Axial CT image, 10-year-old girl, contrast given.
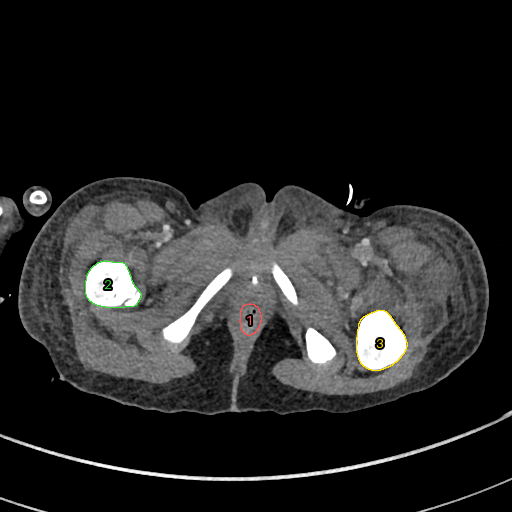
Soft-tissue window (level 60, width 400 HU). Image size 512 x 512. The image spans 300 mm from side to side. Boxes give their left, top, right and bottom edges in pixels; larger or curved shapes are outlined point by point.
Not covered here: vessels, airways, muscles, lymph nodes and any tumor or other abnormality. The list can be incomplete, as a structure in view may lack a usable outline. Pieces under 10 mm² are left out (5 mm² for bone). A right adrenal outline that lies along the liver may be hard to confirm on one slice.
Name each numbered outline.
1: rectum
2: right proximal femur
3: left proximal femur
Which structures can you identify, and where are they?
- Right proximal femur: left=85, top=260, right=141, bottom=307
- Rectum: left=239, top=303, right=261, bottom=335
- Left proximal femur: left=356, top=310, right=407, bottom=370
- Other bones: left=30, top=191, right=45, bottom=203; outline (225, 270) (228, 270) (230, 272) (229, 278) (198, 312) (193, 324) (185, 337) (178, 342) (173, 342) (167, 339) (164, 336) (164, 330) (170, 324) (185, 314) (194, 305) (210, 283); outline (275, 266) (278, 267) (285, 274) (293, 286) (296, 296) (296, 301) (294, 303) (288, 299) (277, 283) (273, 274) (273, 269); left=306, top=328, right=335, bottom=363
- Skin surface: outline (112, 177) (163, 182) (182, 193) (196, 208) (232, 187) (253, 184) (268, 192) (289, 186) (306, 189) (323, 198) (329, 210) (337, 215) (359, 215) (369, 209) (391, 205) (414, 205) (441, 212) (468, 232) (483, 260) (489, 300) (481, 341) (462, 364) (432, 387) (351, 413) (168, 413) (124, 405) (78, 390) (58, 376) (47, 352) (22, 323) (17, 302) (18, 286) (38, 224) (33, 219) (26, 221) (1, 249) (0, 200) (1, 197) (17, 199) (34, 188) (61, 200) (87, 184)